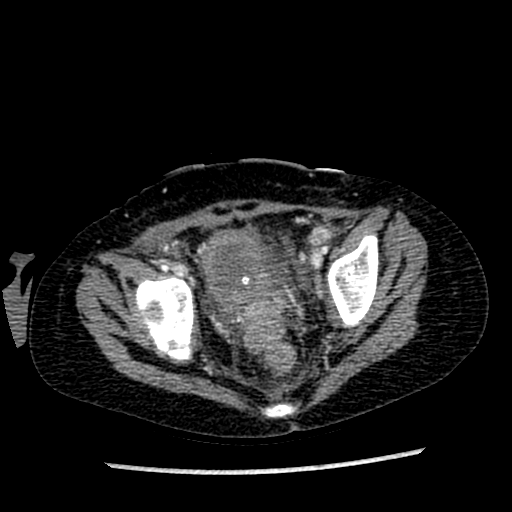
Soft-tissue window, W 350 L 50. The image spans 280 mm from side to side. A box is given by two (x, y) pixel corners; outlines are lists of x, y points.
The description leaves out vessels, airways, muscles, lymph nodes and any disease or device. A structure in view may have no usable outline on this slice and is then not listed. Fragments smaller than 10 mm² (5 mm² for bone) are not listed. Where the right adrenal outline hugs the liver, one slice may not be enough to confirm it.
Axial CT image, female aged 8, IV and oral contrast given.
Outlined structures:
Urinary bladder at outline (228, 233) (249, 236) (257, 245) (263, 268) (264, 284) (255, 293) (237, 298) (222, 298) (213, 291) (210, 285) (204, 260) (205, 247) (215, 236). The rectum is at outline (262, 331) (270, 331) (276, 334) (280, 338) (287, 341) (294, 348) (296, 352) (296, 360) (292, 368) (287, 372) (273, 372) (260, 363) (258, 356) (254, 351) (254, 346) (256, 344) (256, 335). The skeleton is at outline (169, 278) (182, 280) (190, 289) (191, 294) (193, 317) (189, 335) (192, 342) (188, 356) (183, 359) (171, 356) (166, 351) (159, 349) (150, 333) (148, 322) (158, 325) (164, 319) (164, 310) (160, 301) (151, 299) (140, 308) (136, 298) (141, 283) (146, 280) (160, 281); (267, 405)-(291, 415); outline (366, 236) (374, 236) (377, 240) (378, 262) (375, 292) (367, 311) (357, 323) (346, 324) (340, 316) (330, 291) (328, 274) (332, 265) (355, 250). Outer skin contour: outline (245, 158) (286, 160) (380, 178) (411, 190) (448, 216) (471, 244) (487, 284) (487, 320) (483, 334) (470, 354) (436, 384) (385, 407) (320, 429) (262, 439) (225, 439) (177, 431) (76, 401) (53, 389) (41, 377) (12, 331) (3, 302) (6, 288) (18, 276) (36, 277) (82, 229) (169, 171) (190, 164).